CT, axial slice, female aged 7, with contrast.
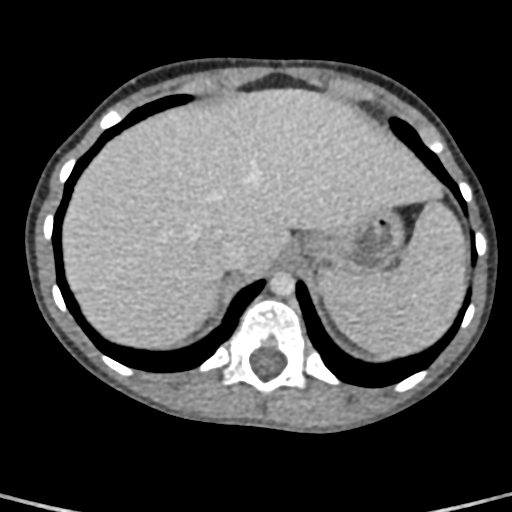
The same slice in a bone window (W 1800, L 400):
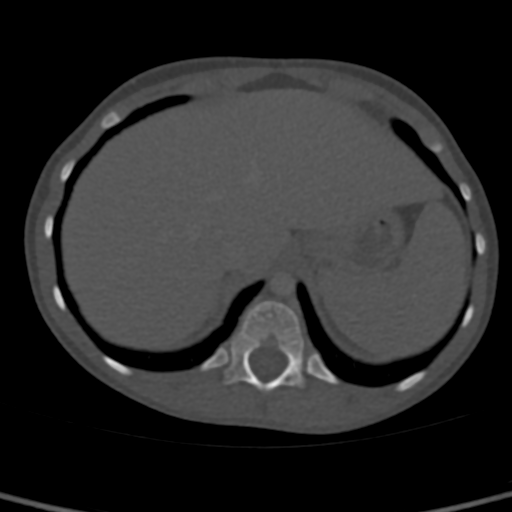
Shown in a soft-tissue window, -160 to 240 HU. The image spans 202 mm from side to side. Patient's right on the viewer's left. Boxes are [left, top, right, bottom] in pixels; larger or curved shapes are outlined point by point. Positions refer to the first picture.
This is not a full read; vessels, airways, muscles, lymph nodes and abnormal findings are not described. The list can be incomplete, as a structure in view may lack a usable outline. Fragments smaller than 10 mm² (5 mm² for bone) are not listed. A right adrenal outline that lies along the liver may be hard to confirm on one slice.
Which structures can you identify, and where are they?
[{"structure": "right lung", "location": ["outline 168,96 184,96 188,99 184,103 151,113 110,137 87,162 73,184 61,218 59,247 63,277 79,313 110,344 145,352 174,352 201,342 218,328 232,301 242,290 260,281 262,287 243,308 229,336 198,365 176,371 150,371 126,365 107,355 82,328 68,308 58,284 52,235 66,182 77,162 107,130 138,108"]},
{"structure": "liver", "location": ["outline 282,89 318,93 349,108 408,153 436,182 441,195 372,207 332,231 292,228 286,243 264,270 231,270 225,273 205,317 189,335 175,343 157,347 138,346 102,332 80,304 64,258 68,210 86,170 112,141 152,118 220,104 254,92"]},
{"structure": "spinal canal", "location": ["[250, 348, 283, 377]"]},
{"structure": "left lung", "location": ["outline 299,283 305,287 327,337 344,354 364,364 389,364 421,354 436,345 457,321 456,327 450,339 426,367 386,385 370,387 350,383 341,379 328,367 314,346 308,334 306,320 296,292", "outline 394,119 404,122 408,126 410,126 415,131 422,144 437,157 439,163 456,186 461,198 461,202 459,201 454,192 422,160 416,152 394,132 391,123"]},
{"structure": "stomach", "location": ["outline 373,209 391,211 399,218 403,229 401,247 394,259 384,268 372,273 348,273 334,267 323,258 303,250 301,242 307,234 325,235 337,232"]},
{"structure": "spleen", "location": ["outline 432,201 444,205 452,213 463,235 464,281 458,305 447,327 430,343 400,355 369,350 350,338 328,312 320,291 318,272 327,268 343,274 365,276 394,270 409,245 418,216"]},
{"structure": "skeleton", "location": ["[44, 215, 52, 238]", "[52, 286, 65, 310]", "[60, 160, 74, 181]", "[100, 111, 120, 128]", "[103, 356, 131, 375]", "[201, 347, 228, 370]", "outline 265,301 279,302 291,309 297,317 303,340 302,386 283,384 264,391 243,380 225,383 228,379 225,371 232,362 231,342 240,331 248,311 with a hole 260,345 278,348 288,359 284,370 266,383 257,378 248,361 250,353", "[306, 353, 337, 384]", "[396, 372, 425, 391]", "[460, 183, 471, 201]", "[462, 305, 474, 327]", "[476, 233, 485, 254]"]},
{"structure": "outer skin contour", "location": ["outline 214,56 335,60 384,74 410,90 441,121 477,179 489,207 497,244 497,275 489,314 477,342 461,364 438,387 412,405 367,425 331,433 298,433 186,419 149,407 97,377 62,344 42,314 28,271 26,222 32,197 48,162 88,117 129,80 166,64"]}]